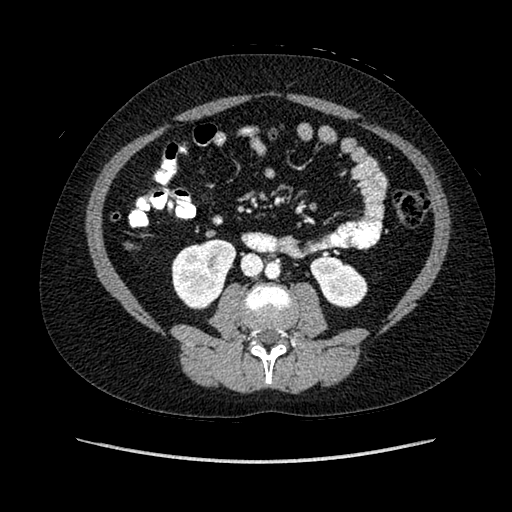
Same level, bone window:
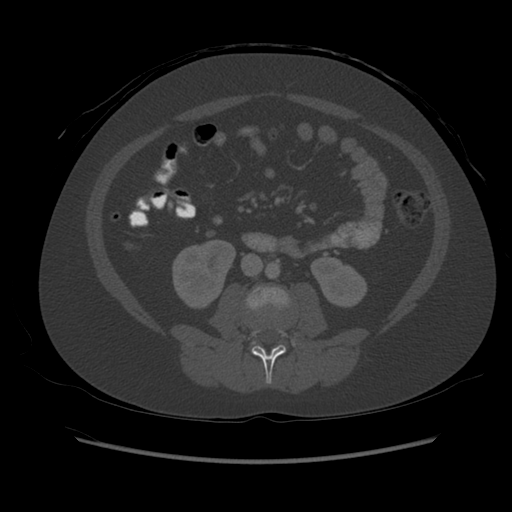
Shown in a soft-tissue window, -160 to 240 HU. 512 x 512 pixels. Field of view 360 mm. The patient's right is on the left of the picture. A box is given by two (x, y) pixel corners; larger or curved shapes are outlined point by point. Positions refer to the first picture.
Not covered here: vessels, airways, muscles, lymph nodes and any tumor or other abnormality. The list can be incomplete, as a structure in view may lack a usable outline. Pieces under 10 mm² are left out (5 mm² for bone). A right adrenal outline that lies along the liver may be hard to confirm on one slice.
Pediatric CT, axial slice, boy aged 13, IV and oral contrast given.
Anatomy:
- Large intestine: (109, 210)-(121, 222); outline (123, 240) (133, 240) (141, 242) (143, 244) (143, 249) (140, 251) (126, 251) (122, 248); (268, 126)-(279, 141); outline (398, 188) (413, 188) (419, 190) (426, 194) (432, 201) (431, 211) (421, 225) (415, 229) (405, 227) (396, 217) (392, 209) (390, 196)
- Small intestine: outline (166, 137) (176, 137) (183, 144) (184, 152) (176, 164) (176, 176) (173, 180) (185, 182) (191, 188) (196, 215) (194, 218) (180, 217) (176, 211) (175, 203) (169, 197) (161, 206) (153, 207) (148, 211) (149, 231) (147, 233) (139, 232) (132, 229) (130, 224) (133, 203) (139, 197) (141, 190) (150, 183) (150, 164) (163, 154) (162, 140); outline (206, 122) (216, 123) (225, 133) (227, 140) (225, 145) (218, 147) (211, 141) (209, 141) (204, 146) (200, 146) (193, 141) (189, 134) (190, 130) (196, 125); (209, 211)-(222, 228); outline (245, 123) (259, 124) (260, 132) (258, 138) (259, 141) (267, 146) (269, 150) (269, 160) (276, 175) (275, 178) (267, 179) (262, 175) (259, 161) (254, 154) (249, 140) (246, 138) (237, 137) (235, 131) (236, 127); outline (345, 136) (355, 137) (385, 169) (387, 195) (382, 202) (384, 222) (378, 241) (366, 251) (330, 248) (307, 253) (301, 258) (281, 253) (282, 234) (295, 236) (302, 246) (312, 244) (335, 230) (342, 220) (355, 219) (361, 213) (362, 194) (350, 174) (355, 164) (339, 145) (340, 139); outline (301, 121) (306, 121) (313, 125) (329, 124) (333, 126) (336, 131) (335, 140) (327, 141) (321, 138) (314, 138) (308, 140) (300, 139) (296, 135) (294, 127) (296, 123)
- Right kidney: outline (214, 239) (229, 242) (235, 249) (235, 256) (219, 295) (207, 306) (195, 309) (185, 304) (174, 288) (172, 282) (173, 260) (186, 247)
- Duodenum: outline (254, 232) (266, 233) (275, 236) (278, 241) (277, 250) (262, 252) (247, 246) (242, 241) (241, 236) (244, 233)
- Left kidney: outline (326, 255) (339, 258) (345, 264) (353, 267) (365, 280) (367, 288) (365, 294) (357, 304) (351, 307) (342, 307) (330, 302) (324, 296) (318, 280) (310, 269) (310, 264) (315, 258)
- Skeleton: outline (258, 287) (277, 287) (283, 290) (288, 298) (287, 303) (275, 305) (268, 302) (254, 309) (251, 308) (247, 304) (246, 299) (249, 294); outline (280, 344) (285, 347) (285, 351) (275, 359) (271, 368) (271, 382) (267, 383) (265, 372) (266, 371) (263, 366) (263, 362) (259, 356) (252, 353) (251, 349) (254, 346) (258, 345) (263, 348) (265, 352) (269, 355) (272, 349)
- Outer skin contour: outline (257, 52) (324, 56) (380, 78) (425, 118) (463, 171) (481, 211) (491, 245) (495, 269) (493, 308) (487, 329) (471, 356) (452, 375) (428, 391) (393, 405) (339, 417) (301, 417) (284, 413) (203, 419) (174, 417) (121, 401) (101, 391) (80, 376) (52, 342) (40, 305) (42, 251) (58, 199) (90, 141) (130, 98) (165, 74) (212, 56)